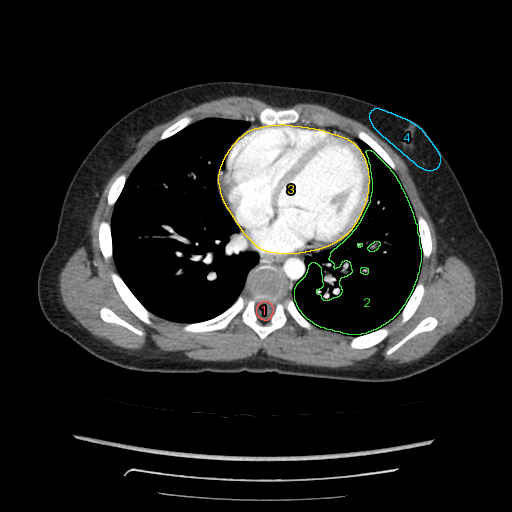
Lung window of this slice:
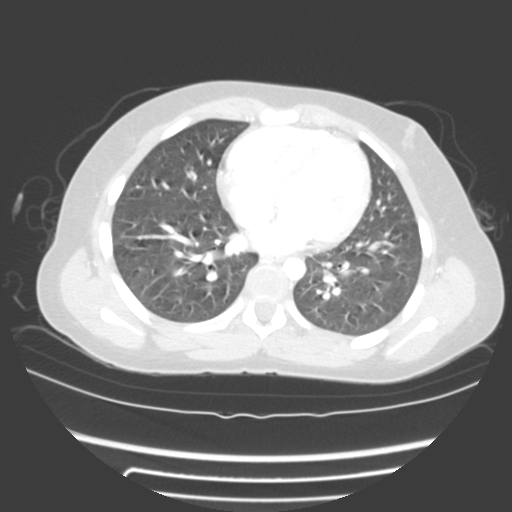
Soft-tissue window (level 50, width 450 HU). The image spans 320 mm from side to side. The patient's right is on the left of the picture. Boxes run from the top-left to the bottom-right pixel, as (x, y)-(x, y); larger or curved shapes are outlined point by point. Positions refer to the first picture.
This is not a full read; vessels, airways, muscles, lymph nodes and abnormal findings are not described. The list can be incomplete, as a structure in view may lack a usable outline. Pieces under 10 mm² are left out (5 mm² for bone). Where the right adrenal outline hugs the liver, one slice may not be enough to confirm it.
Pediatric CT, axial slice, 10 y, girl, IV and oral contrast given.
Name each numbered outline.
1: vertebral canal
2: left lung
3: heart
4: left breast
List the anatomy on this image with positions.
- Vertebral canal: outline (262, 301) (267, 301) (271, 303) (273, 307) (271, 317) (267, 320) (259, 318) (256, 314) (256, 307)
- Right lung: outline (209, 119) (246, 125) (224, 150) (215, 172) (219, 201) (235, 229) (216, 238) (214, 249) (202, 252) (185, 247) (176, 249) (173, 254) (183, 265) (173, 274) (180, 276) (188, 267) (198, 265) (203, 268) (205, 279) (213, 282) (218, 278) (218, 260) (250, 252) (256, 255) (257, 260) (245, 274) (236, 297) (221, 312) (199, 321) (175, 321) (150, 310) (122, 277) (114, 257) (112, 219) (130, 176) (152, 149) (186, 128) with a hole (190, 170) (197, 176) (194, 181) (187, 176) with a hole (163, 222) (194, 238) (199, 246) (185, 247) (165, 238) (160, 227); area 70.1 cm²
- Left lung: outline (366, 150) (373, 151) (390, 168) (407, 197) (417, 224) (421, 262) (409, 297) (392, 319) (366, 333) (347, 334) (320, 327) (307, 319) (296, 305) (294, 288) (305, 275) (308, 265) (315, 262) (321, 267) (323, 282) (316, 292) (324, 300) (341, 293) (339, 280) (352, 271) (350, 263) (345, 260) (334, 269) (328, 258) (330, 252) (356, 227) (370, 201) (372, 179) with a hole (375, 241) (380, 244) (370, 251) (367, 248); area 45.9 cm²
- Heart: outline (280, 124) (319, 129) (347, 138) (365, 158) (369, 183) (364, 207) (352, 229) (328, 246) (299, 253) (260, 249) (243, 233) (222, 199) (218, 174) (231, 146) (249, 130); area 60.9 cm²
- Esophagus: (266, 254)-(283, 262)
- Left breast: outline (374, 108) (391, 112) (421, 128) (440, 155) (439, 166) (429, 171) (417, 166) (383, 137) (373, 127) (369, 119) (369, 113); area 8.7 cm²
- Bone: outline (103, 223) (108, 225) (111, 237) (111, 254) (107, 257) (104, 256) (99, 246) (99, 228); outline (102, 308) (107, 308) (111, 310) (120, 319) (122, 319) (139, 330) (141, 332) (141, 335) (122, 325) (104, 321) (100, 315) (100, 311); outline (121, 176) (123, 176) (124, 178) (123, 186) (116, 199) (112, 203) (109, 203) (108, 193) (110, 188) (112, 184); outline (112, 275) (117, 276) (123, 282) (144, 308) (147, 312) (148, 322) (140, 319) (125, 304) (116, 289); (162, 118)-(188, 137); outline (240, 298) (243, 301) (243, 306) (224, 327) (204, 332) (193, 332) (186, 329) (187, 326) (192, 324) (205, 322) (219, 316) (228, 310); outline (251, 301) (254, 304) (253, 308) (256, 317) (255, 322) (259, 326) (267, 327) (272, 324) (272, 317) (279, 304) (283, 308) (283, 313) (286, 318) (283, 325) (271, 331) (264, 338) (261, 338) (250, 326) (244, 322) (242, 317) (247, 305); outline (266, 109) (273, 110) (275, 112) (293, 110) (297, 114) (297, 119) (293, 123) (283, 125) (280, 125) (275, 121) (270, 124) (265, 124) (260, 120) (260, 115); (287, 302)-(308, 327); outline (379, 330) (385, 330) (387, 333) (377, 343) (366, 348) (352, 347) (351, 344) (354, 339); outline (361, 132) (369, 136) (389, 156) (393, 162) (393, 166) (391, 166) (359, 136); outline (427, 317) (432, 317) (437, 321) (437, 324) (433, 329) (429, 331) (420, 332) (406, 340) (391, 353) (389, 354) (387, 352) (407, 336) (422, 320); outline (419, 285) (421, 285) (424, 290) (422, 298) (412, 315) (404, 321) (403, 311) (412, 294); outline (420, 219) (422, 219) (427, 224) (432, 242) (432, 248) (428, 255) (424, 253) (422, 247) (419, 228)
- Body surface (skin): outline (211, 82) (249, 82) (333, 92) (369, 102) (417, 124) (451, 168) (497, 260) (503, 296) (500, 314) (492, 329) (472, 346) (431, 369) (404, 379) (376, 382) (273, 372) (139, 371) (94, 356) (55, 327) (40, 305) (38, 277) (56, 235) (66, 192) (84, 159) (110, 128) (136, 108) (170, 92)